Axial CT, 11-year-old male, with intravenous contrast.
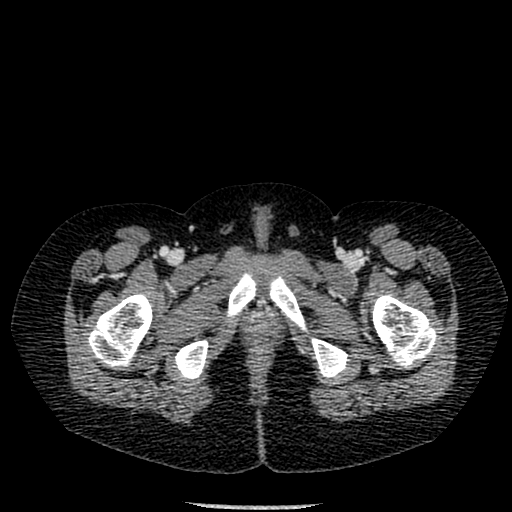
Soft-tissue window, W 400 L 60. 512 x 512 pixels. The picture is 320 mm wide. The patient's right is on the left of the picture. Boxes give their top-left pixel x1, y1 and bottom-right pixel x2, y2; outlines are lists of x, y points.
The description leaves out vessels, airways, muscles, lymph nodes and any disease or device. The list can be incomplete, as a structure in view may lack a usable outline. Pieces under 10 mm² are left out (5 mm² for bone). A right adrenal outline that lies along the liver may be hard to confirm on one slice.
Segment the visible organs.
- Upper right femur: outline [134, 295, 143, 296, 148, 301, 151, 308, 151, 321, 129, 361, 123, 366, 113, 366, 97, 357, 91, 347, 89, 337, 98, 319, 104, 313]; area 11.7 cm²
- Rectum: x1=251 y1=335 x2=268 y2=359; area 1.4 cm²
- Prostate gland: x1=253 y1=314 x2=270 y2=332; area 1.1 cm²
- Upper left femur: outline [382, 296, 390, 296, 404, 305, 418, 310, 426, 317, 433, 329, 435, 334, 433, 347, 426, 357, 417, 363, 411, 365, 397, 363, 390, 356, 378, 335, 373, 322, 373, 309, 376, 301]; area 11.9 cm²
- Remaining bones: x1=176 y1=340 x2=207 y2=378; x1=229 y1=274 x2=255 y2=314; outline [279, 277, 282, 279, 286, 287, 295, 297, 299, 311, 303, 319, 302, 326, 289, 317, 270, 296, 271, 284]; x1=312 y1=339 x2=347 y2=377
- Body surface (skin): outline [256, 182, 297, 186, 333, 208, 368, 200, 427, 204, 452, 215, 482, 244, 505, 288, 505, 311, 491, 354, 475, 386, 451, 420, 431, 440, 379, 461, 336, 471, 279, 473, 255, 469, 230, 475, 196, 473, 151, 463, 90, 441, 70, 430, 49, 406, 16, 344, 12, 312, 22, 279, 52, 232, 73, 215, 96, 206, 139, 202, 182, 210, 220, 188]